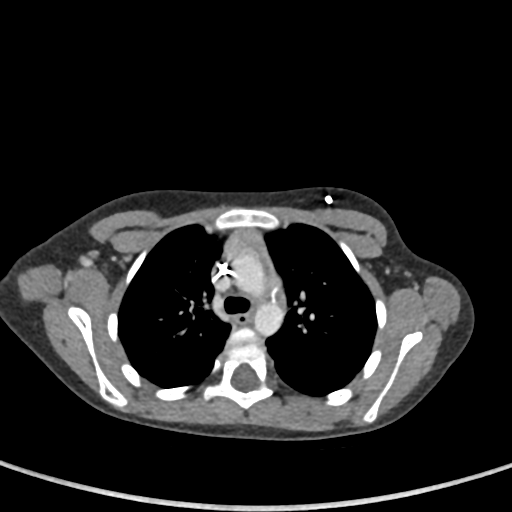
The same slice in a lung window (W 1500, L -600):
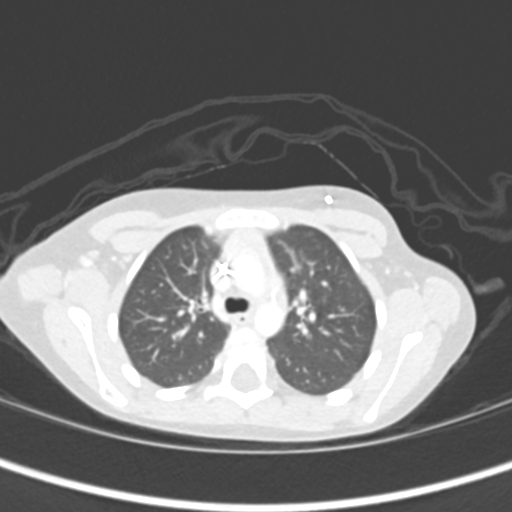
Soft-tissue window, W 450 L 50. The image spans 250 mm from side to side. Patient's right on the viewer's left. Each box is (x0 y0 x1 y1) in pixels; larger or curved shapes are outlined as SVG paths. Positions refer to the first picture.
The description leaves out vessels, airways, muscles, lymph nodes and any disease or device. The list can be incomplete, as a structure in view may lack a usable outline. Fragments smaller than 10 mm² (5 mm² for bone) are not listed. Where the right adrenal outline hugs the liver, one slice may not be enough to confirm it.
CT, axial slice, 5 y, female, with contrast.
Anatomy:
Spinal canal: (232 363 257 391)
Right lung: outline M186 226L201 227L207 236L213 237L220 251L209 268L213 294L209 297L203 288L199 300L179 295L189 303L187 311L192 321L196 318L195 311L200 308L211 312L228 325L229 330L203 378L194 383L163 387L142 375L132 364L118 332V315L126 292L147 256L171 232Z; 28.6 cm²
Left lung: outline M294 224L316 228L337 245L367 288L375 308V333L363 365L344 385L323 395H310L289 385L278 373L266 344L282 327L292 309L301 317L307 309L303 289L290 304L288 302L284 279L276 268L266 240L268 235Z; 31.0 cm²
Thymus: outline M241 228H253L261 234L274 271V275H272L265 269L258 253L250 244L245 245L233 258H228L225 256L224 248L226 242L235 230Z; 2.5 cm²
Esophagus: (234 315 249 325)
Bones: outline M71 308H79L84 311L89 317L91 325V339L95 360L99 369L107 380L125 399V403L123 405H117L104 398L101 394L100 384L96 372L97 367L94 363V359L82 333L68 313Z; (108 315 117 338); (122 365 139 385); (128 255 143 279); (157 387 185 399); outline M249 344H253L262 352L265 361V376L262 379L260 378L256 371L247 362H241L234 368L231 374L230 384L234 389L243 393L265 387L270 391V394L247 407H243L234 400L222 395L206 397V390L210 387L217 386L222 381L224 365L230 356V352L235 348L247 346Z; (217 210 276 227); (232 329 253 341); (328 390 350 405); (342 245 357 267); (364 351 380 377); outline M415 332H419L421 334V338L406 352L402 358L391 384L379 402L375 417L372 420L368 421L365 418V416L388 384L399 358L402 341L407 335Z; (376 302 385 325)
Skin surface: outline M310 187L343 188L376 202L389 215L404 241L416 253L453 274L471 302L473 326L458 357L413 408L379 429L324 440L273 441L198 436L131 423L108 415L77 396L1 323V274L28 250L107 202L150 190L249 192Z